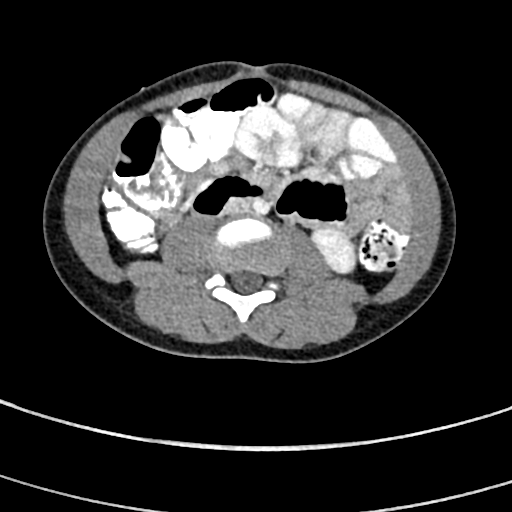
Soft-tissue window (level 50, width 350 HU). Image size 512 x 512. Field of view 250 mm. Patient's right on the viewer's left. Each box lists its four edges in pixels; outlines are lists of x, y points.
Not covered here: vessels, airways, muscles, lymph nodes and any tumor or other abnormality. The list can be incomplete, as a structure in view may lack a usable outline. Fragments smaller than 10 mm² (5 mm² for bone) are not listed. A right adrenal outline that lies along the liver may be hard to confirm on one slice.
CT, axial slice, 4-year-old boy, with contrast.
Anatomy:
[{"structure": "large intestine", "location": ["outline (146, 114) (157, 117) (161, 124) (153, 178) (145, 189) (130, 186) (125, 197) (148, 214) (157, 226) (160, 247) (153, 254) (135, 253) (121, 244) (111, 229) (102, 201) (103, 185) (122, 136) (133, 122)", "left=357, top=216, right=410, bottom=272"], "area": "17.7 cm²"},
{"structure": "small intestine", "location": ["outline (248, 76) (268, 78) (281, 92) (334, 106) (370, 121) (389, 145) (405, 180) (412, 204) (411, 230) (391, 225) (380, 214) (375, 214) (354, 236) (336, 227) (312, 228) (289, 221) (274, 210) (270, 189) (265, 184) (242, 173) (229, 171) (204, 182) (191, 196) (185, 216) (161, 233) (156, 218) (127, 194) (130, 189) (137, 193) (145, 192) (154, 183) (166, 114) (183, 102) (205, 98) (230, 81)"], "area": "64.8 cm²"},
{"structure": "duodenum", "location": ["outline (231, 173) (244, 176) (261, 184) (266, 188) (267, 195) (260, 199) (242, 197) (230, 199) (223, 213) (217, 218) (205, 219) (193, 215) (190, 212) (190, 203) (196, 193) (211, 180)"], "area": "4.9 cm²"},
{"structure": "left kidney", "location": ["left=312, top=228, right=355, bottom=273"], "area": "3.2 cm²"},
{"structure": "bones", "location": ["outline (216, 274) (219, 274) (223, 278) (224, 283) (222, 286) (224, 288) (241, 296) (248, 296) (264, 290) (271, 290) (275, 295) (273, 299) (269, 302) (258, 304) (250, 312) (246, 320) (241, 321) (236, 311) (228, 303) (218, 299) (213, 295) (212, 293) (219, 286) (218, 285) (215, 285) (210, 288) (206, 287) (206, 282)", "left=218, top=218, right=270, bottom=245"]},
{"structure": "skin surface", "location": ["outline (210, 62) (238, 62) (251, 66) (287, 63) (326, 72) (356, 86) (390, 108) (416, 131) (431, 150) (447, 178) (454, 199) (454, 245) (439, 284) (402, 323) (359, 349) (317, 362) (188, 357) (148, 347) (117, 332) (86, 310) (64, 286) (48, 256) (43, 229) (45, 197) (59, 163) (80, 135) (107, 110) (158, 80)"]}]